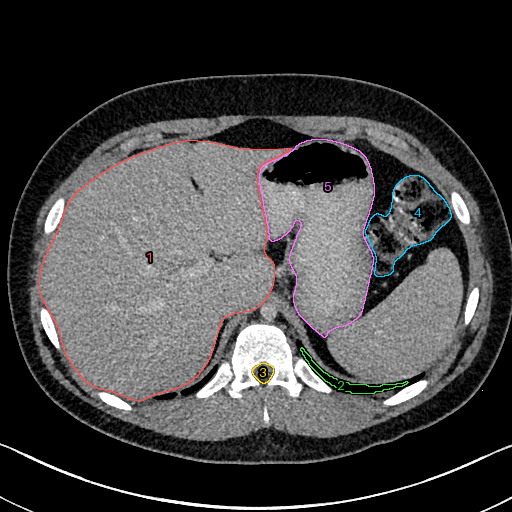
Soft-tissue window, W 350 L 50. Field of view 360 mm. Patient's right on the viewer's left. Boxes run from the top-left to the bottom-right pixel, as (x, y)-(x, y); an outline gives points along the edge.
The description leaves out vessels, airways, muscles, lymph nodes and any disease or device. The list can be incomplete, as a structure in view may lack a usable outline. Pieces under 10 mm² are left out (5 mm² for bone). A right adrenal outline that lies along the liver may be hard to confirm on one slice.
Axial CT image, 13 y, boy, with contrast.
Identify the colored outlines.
1: liver
2: left lung
3: vertebral canal
4: large bowel
5: stomach
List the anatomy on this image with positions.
| Organ or tissue | Where |
|---|---|
| Vertebral canal | (252, 363)-(273, 383) |
| Left lung | outline (301, 347) (324, 372) (338, 380) (348, 382) (350, 384) (366, 384) (369, 386) (379, 386) (382, 384) (395, 384) (402, 383) (405, 381) (408, 382) (402, 386) (396, 386) (389, 389) (384, 389) (382, 391) (376, 391) (374, 393) (351, 393) (349, 391) (343, 391) (325, 381) (309, 365) (300, 350); area 4.3 cm² |
| Liver | outline (185, 140) (250, 149) (291, 148) (262, 164) (257, 172) (267, 234) (264, 251) (274, 264) (274, 280) (268, 296) (258, 307) (223, 319) (211, 355) (196, 377) (180, 387) (134, 400) (90, 385) (73, 367) (64, 352) (58, 328) (40, 296) (40, 269) (66, 205) (79, 189) (128, 158); area 221.4 cm² |
| Spleen | outline (437, 248) (447, 248) (454, 253) (462, 279) (459, 314) (447, 343) (425, 369) (414, 375) (362, 379) (351, 374) (331, 354) (327, 346) (328, 335) (375, 307) (412, 271) (423, 265) (428, 254); area 51.8 cm² |
| Stomach | outline (311, 139) (332, 140) (359, 150) (369, 163) (374, 183) (374, 196) (363, 229) (373, 256) (363, 308) (356, 319) (330, 330) (325, 337) (298, 314) (293, 302) (296, 276) (289, 255) (301, 223) (296, 220) (285, 235) (271, 241) (259, 184) (263, 165); area 79.8 cm² |
| Large bowel | outline (409, 175) (423, 177) (444, 199) (451, 217) (430, 240) (408, 248) (394, 262) (390, 274) (376, 276) (376, 257) (365, 229) (374, 214) (385, 216) (389, 212) (395, 185); area 23.6 cm² |
| Bone | outline (43, 309) (49, 314) (51, 318) (57, 336) (58, 347) (51, 341) (42, 325) (41, 312); outline (60, 199) (63, 201) (63, 209) (61, 216) (56, 226) (52, 230) (47, 232) (45, 230) (46, 220) (53, 206); outline (101, 392) (114, 395) (125, 402) (130, 407) (130, 409) (121, 409) (106, 403) (99, 395); outline (223, 364) (229, 365) (229, 370) (231, 373) (226, 383) (207, 397) (199, 397) (197, 395) (198, 392) (215, 377) (218, 370); outline (260, 324) (273, 326) (283, 333) (291, 352) (293, 369) (298, 361) (302, 360) (330, 390) (325, 392) (313, 388) (295, 371) (293, 373) (295, 380) (301, 387) (296, 395) (290, 395) (287, 388) (279, 384) (268, 384) (275, 369) (264, 359) (251, 369) (251, 374) (258, 384) (242, 388) (238, 392) (240, 397) (232, 396) (230, 394) (231, 384) (236, 377) (232, 367) (232, 357) (238, 336) (248, 326); (264, 411)-(268, 420); outline (420, 381) (426, 382) (425, 387) (414, 396) (392, 405) (384, 402) (404, 388); outline (453, 193) (457, 194) (460, 197) (468, 211) (469, 221) (467, 223) (463, 222) (456, 214) (452, 204); outline (475, 288) (477, 289) (478, 293) (477, 303) (473, 315) (470, 320) (466, 323) (466, 305) (470, 294) |
| Body surface (skin) | outline (280, 73) (341, 76) (401, 92) (445, 121) (475, 155) (495, 190) (511, 236) (510, 330) (491, 370) (462, 406) (436, 423) (358, 453) (316, 463) (242, 465) (193, 461) (131, 445) (86, 425) (57, 405) (40, 387) (26, 364) (14, 330) (8, 297) (8, 246) (14, 214) (30, 176) (65, 130) (97, 106) (124, 92) (184, 78) |